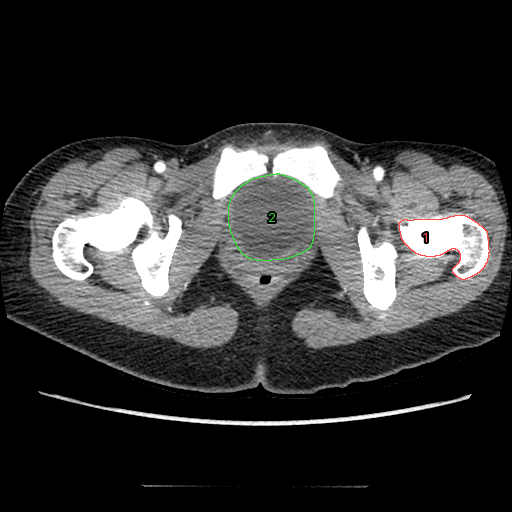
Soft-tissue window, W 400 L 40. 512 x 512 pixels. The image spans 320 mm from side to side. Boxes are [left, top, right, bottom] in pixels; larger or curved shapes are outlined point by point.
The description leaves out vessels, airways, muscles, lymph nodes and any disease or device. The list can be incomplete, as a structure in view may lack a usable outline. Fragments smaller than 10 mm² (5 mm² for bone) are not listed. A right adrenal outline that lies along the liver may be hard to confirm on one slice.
Transverse CT slice, 15-year-old female, with intravenous and oral contrast.
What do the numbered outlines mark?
1: left proximal femur
2: urinary bladder
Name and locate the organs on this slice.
- Urinary bladder: outline 276,173 297,180 311,192 314,201 313,240 308,249 288,258 251,259 240,252 230,232 229,201 248,180
- Rectum: [243, 272, 281, 297]
- Right proximal femur: outline 128,198 140,201 145,210 146,226 140,235 124,247 113,250 101,250 84,243 81,246 82,255 92,266 92,272 83,279 63,273 54,260 52,249 53,237 58,226 67,219 81,220 106,214 114,210 122,200
- Left proximal femur: outline 454,215 465,215 487,231 489,249 487,262 479,272 465,279 457,277 452,272 452,268 460,259 460,254 456,249 452,248 435,256 420,255 411,250 400,237 398,223 403,219 441,219
- Other bones: outline 170,216 174,216 180,221 181,233 167,272 168,288 165,293 156,296 149,293 142,285 142,280 134,265 132,253 150,237 152,232 155,232 160,238 164,238 168,233 168,219; [146, 210, 151, 225]; [214, 148, 267, 198]; [274, 146, 338, 197]; [358, 229, 396, 309]
- Skin surface: outline 251,122 306,124 357,142 407,140 451,144 487,158 497,173 510,214 511,239 510,297 494,339 486,345 458,351 384,379 337,389 297,395 262,389 201,393 166,387 118,371 48,339 10,317 1,297 1,214 17,184 40,160 62,146 89,138 132,136 186,144 230,126